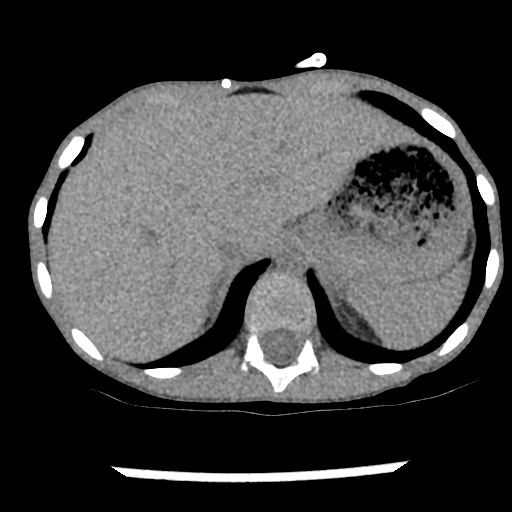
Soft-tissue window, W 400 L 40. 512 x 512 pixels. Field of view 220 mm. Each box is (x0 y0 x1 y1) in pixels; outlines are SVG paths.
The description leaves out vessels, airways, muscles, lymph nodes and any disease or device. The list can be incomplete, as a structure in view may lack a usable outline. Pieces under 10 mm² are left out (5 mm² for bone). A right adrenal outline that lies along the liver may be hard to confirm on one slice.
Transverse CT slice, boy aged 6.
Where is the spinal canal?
At (260 331 298 365).
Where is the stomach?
Outline M416 139L426 140L443 152L458 167L465 181L470 218L460 256L442 273L412 281L342 283L327 277L302 245L298 232L300 218L337 192L351 165L362 153L377 146Z.
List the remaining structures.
- Right lung: outline M55 191V204L50 219L48 221V227L45 232L44 227L49 211V201Z; (77 139 90 160); outline M261 260H267L268 263L257 276L245 298L243 318L235 336L222 349L193 363L176 367L145 366L177 352L203 336L216 323L234 279L247 266Z
- Liver: outline M238 96L305 97L354 104L391 120L413 137L377 143L359 152L334 193L289 218L270 249L249 254L235 238H221L216 244L222 259L221 268L209 290L203 320L185 342L149 359L132 360L113 355L72 322L56 288L49 238L62 188L87 158L102 131L117 117L130 112L182 108Z
- Left lung: outline M366 91L380 92L406 104L432 128L455 143L475 177L477 191L485 205L489 231V252L483 284L467 316L434 349L400 363L359 361L337 351L325 339L318 326L316 302L308 283L309 271L321 287L333 317L346 334L372 346L406 352L421 348L439 336L460 309L472 279V261L478 235L474 224L472 194L466 174L458 162L435 141L363 97L361 94Z
- Left adrenal gland: outline M325 280H327L334 288L345 312L355 319L357 325L356 327L349 322L347 316L342 311L334 294Z
- Spleen: outline M459 264L468 267L467 285L461 301L444 326L419 345L407 348L388 346L346 297V289L352 285L422 282L438 278Z
- Bones: (34 198 46 227); (37 263 51 297); (58 136 83 167); (72 329 101 359); (145 368 180 378); outline M253 335L256 337L263 354V361L278 369L297 365L298 357L306 342L308 341L311 344L313 354L317 362V368L312 366L309 370L294 377L281 391H275L269 378L261 370L245 359L248 342Z; (370 364 401 374); (422 109 454 137); (439 324 467 355); (477 175 493 204); (486 250 498 287)
- Skin surface: outline M332 67L364 74L440 110L451 121L491 183L495 196L494 226L499 273L467 342L438 367L384 393L355 401L307 405H210L170 401L117 381L87 363L70 346L44 307L34 283L30 259L32 210L62 143L101 108L146 84L168 80L258 81Z